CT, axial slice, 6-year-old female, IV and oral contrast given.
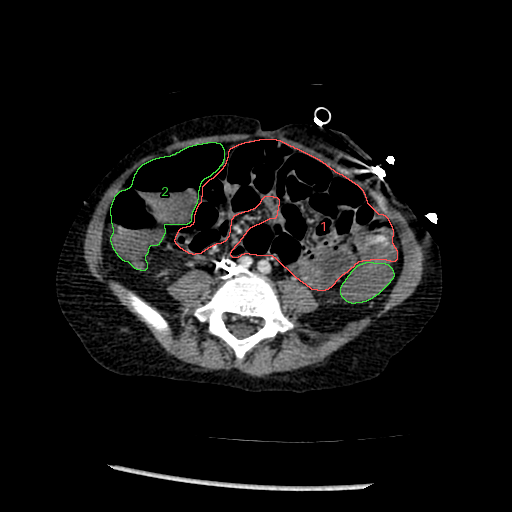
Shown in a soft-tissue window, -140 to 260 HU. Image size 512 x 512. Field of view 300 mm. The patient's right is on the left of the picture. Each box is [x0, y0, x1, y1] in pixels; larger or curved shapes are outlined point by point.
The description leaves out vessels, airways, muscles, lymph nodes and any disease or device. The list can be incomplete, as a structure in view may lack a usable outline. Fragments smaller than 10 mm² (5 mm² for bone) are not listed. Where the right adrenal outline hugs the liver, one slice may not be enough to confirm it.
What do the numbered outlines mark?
1: small intestine
2: large intestine
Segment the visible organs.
[{"structure": "large intestine", "location": ["outline 207,142 220,143 224,159 219,168 201,182 191,221 187,224 165,224 161,241 151,245 145,256 147,268 134,268 117,255 110,241 113,232 110,207 114,196 131,185 142,164", "[340, 262, 394, 303]"], "area": "32.0 cm²"},
{"structure": "small intestine", "location": ["outline 259,139 280,140 319,159 357,184 367,202 388,218 393,229 392,242 397,250 397,259 359,261 331,287 317,290 296,278 271,255 245,253 232,257 231,250 250,227 276,216 279,200 272,196 265,196 255,208 235,215 225,241 195,254 180,248 174,241 175,236 180,228 193,223 201,201 202,186 223,167 230,148"], "area": "64.8 cm²"},
{"structure": "bones", "location": ["outline 133,296 155,311 163,319 166,326 162,329 158,329 150,323 136,310 132,304 133,300 131,298", "outline 240,277 244,279 258,277 267,283 277,300 282,315 292,325 284,331 278,330 273,336 262,338 240,358 224,339 210,331 208,321 201,321 194,314 198,307 209,303 228,281 with a hole 224,311 261,316 265,320 265,325 252,336 238,340 226,329 222,321 221,314"]},
{"structure": "skin surface", "location": ["outline 212,114 244,116 268,130 307,122 338,130 359,147 372,162 373,171 384,178 427,225 441,259 439,302 423,328 374,377 318,391 245,391 210,383 123,375 103,367 86,350 66,320 56,293 56,270 68,231 86,199 139,144 175,124"]}]